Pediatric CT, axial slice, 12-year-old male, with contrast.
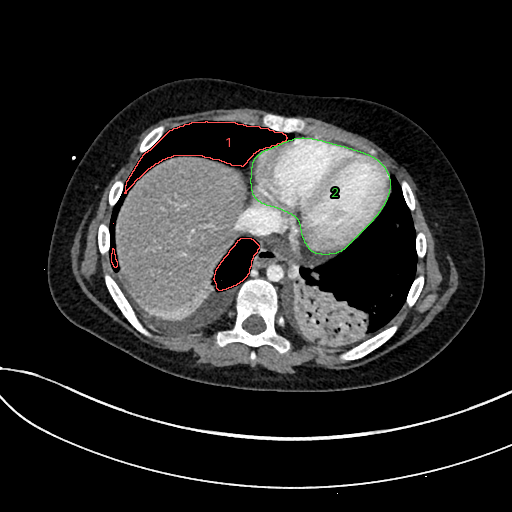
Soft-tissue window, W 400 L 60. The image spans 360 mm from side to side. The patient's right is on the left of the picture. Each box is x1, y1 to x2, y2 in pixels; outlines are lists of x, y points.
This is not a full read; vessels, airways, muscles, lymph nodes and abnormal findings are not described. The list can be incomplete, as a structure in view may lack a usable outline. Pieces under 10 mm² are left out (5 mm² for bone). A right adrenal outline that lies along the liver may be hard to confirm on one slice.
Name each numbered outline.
1: right lung
2: heart
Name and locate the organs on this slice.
[{"structure": "right lung", "location": ["x1=111 y1=248 x2=117 y2=267", "outline [205, 121, 259, 126, 282, 132, 287, 138, 281, 143, 260, 149, 243, 166, 231, 165, 201, 155, 168, 157, 149, 168, 124, 193, 126, 181, 142, 155, 169, 130, 191, 122]", "outline [240, 238, 251, 238, 259, 245, 259, 248, 251, 261, 249, 273, 236, 285, 226, 289, 218, 290, 213, 279, 215, 270, 229, 250]"]},
{"structure": "liver", "location": ["outline [179, 157, 207, 158, 236, 169, 246, 181, 246, 198, 233, 226, 236, 237, 214, 264, 208, 281, 195, 298, 181, 308, 155, 309, 135, 295, 124, 277, 117, 254, 116, 225, 122, 205, 136, 183, 159, 164]"]},
{"structure": "spinal canal", "location": ["x1=244 y1=315 x2=265 y2=333"]},
{"structure": "heart", "location": ["outline [302, 137, 368, 154, 377, 159, 389, 175, 389, 193, 378, 214, 344, 249, 336, 253, 311, 251, 293, 215, 261, 203, 252, 194, 250, 178, 254, 158, 264, 150]"]},
{"structure": "esophagus", "location": ["x1=253 y1=249 x2=281 y2=268"]},
{"structure": "left lung", "location": ["outline [393, 179, 401, 188, 413, 220, 416, 270, 399, 311, 385, 325, 370, 331, 368, 315, 363, 310, 338, 299, 330, 291, 308, 283, 300, 270, 314, 268, 340, 256, 380, 214, 390, 195]"]},
{"structure": "bones", "location": ["x1=98 y1=225 x2=109 y2=253", "outline [106, 276, 109, 276, 117, 285, 129, 304, 138, 323, 146, 333, 137, 329, 124, 315, 112, 297, 106, 285]", "x1=109 y1=182 x2=122 y2=204", "outline [160, 127, 162, 128, 160, 136, 151, 146, 144, 151, 141, 151, 140, 146, 146, 136, 153, 130]", "outline [250, 280, 263, 280, 269, 283, 274, 289, 276, 310, 273, 316, 273, 329, 278, 336, 289, 344, 287, 352, 280, 352, 267, 343, 258, 346, 248, 345, 241, 341, 231, 341, 224, 345, 218, 343, 217, 337, 219, 333, 234, 329, 238, 317, 238, 295, 243, 285] with a hole [251, 313, 260, 314, 266, 322, 266, 329, 260, 334, 252, 335, 241, 328, 242, 321]", "x1=264 y1=115 x2=299 y2=130", "outline [394, 326, 395, 331, 393, 334, 383, 343, 371, 351, 361, 357, 354, 359, 345, 359, 343, 357, 345, 354, 365, 341]", "outline [403, 183, 406, 183, 408, 185, 413, 194, 415, 201, 415, 206, 413, 209, 409, 207, 404, 197, 402, 187]", "outline [420, 277, 423, 278, 423, 285, 421, 291, 414, 303, 410, 305, 407, 301, 408, 293, 414, 281]", "x1=416 y1=233 x2=426 y2=256"]},
{"structure": "skin surface", "location": ["outline [191, 78, 228, 80, 285, 94, 367, 100, 399, 112, 430, 136, 467, 194, 479, 226, 485, 266, 483, 288, 475, 310, 437, 355, 407, 375, 369, 387, 343, 391, 254, 391, 200, 383, 166, 373, 82, 329, 61, 312, 50, 291, 48, 255, 60, 204, 76, 163, 104, 127, 135, 99, 164, 84]"]}]